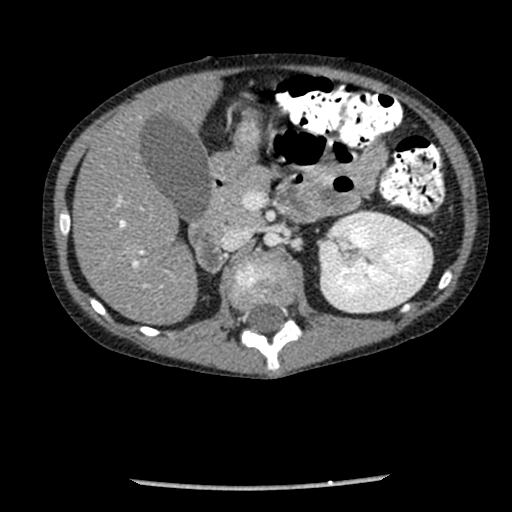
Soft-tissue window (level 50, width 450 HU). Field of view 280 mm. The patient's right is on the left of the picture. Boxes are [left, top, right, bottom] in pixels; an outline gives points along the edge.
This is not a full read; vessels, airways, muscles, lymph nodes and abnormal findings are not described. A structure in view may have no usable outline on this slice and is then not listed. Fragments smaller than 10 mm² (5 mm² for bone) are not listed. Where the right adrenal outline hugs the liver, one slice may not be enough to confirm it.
Axial CT image, girl, 9 years old.
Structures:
[{"structure": "liver", "location": ["outline 210,76 218,78 222,88 199,129 180,112 167,106 148,110 135,127 134,144 139,165 150,185 177,219 177,234 190,252 197,284 195,302 185,317 165,324 145,323 110,305 82,270 74,246 72,225 76,184 92,141 116,113 168,84"], "area": "area 58.7 cm²"},
{"structure": "gallbladder", "location": ["outline 158,108 167,108 184,118 207,153 213,177 213,199 207,216 199,223 188,222 174,211 151,184 140,162 136,139 138,125 146,114"], "area": "area 18.5 cm²"},
{"structure": "duodenum", "location": ["outline 215,176 228,181 221,191 220,205 216,222 222,263 216,271 210,272 202,267 198,262 196,253 188,237 188,228 191,225 199,225 203,223 209,217 215,200"], "area": "area 5.0 cm²"},
{"structure": "stomach", "location": ["outline 247,107 255,108 261,114 261,139 258,147 259,159 246,166 233,178 220,176 214,171 210,158 217,152 226,152 232,148 242,112"], "area": "area 6.0 cm²"},
{"structure": "pancreas", "location": ["outline 252,165 260,165 268,169 275,166 281,172 280,176 271,179 268,192 250,190 241,198 243,208 249,212 259,212 265,222 261,225 222,229 219,224 222,194 231,180 236,179 246,168"], "area": "area 6.5 cm²"},
{"structure": "vertebral canal", "location": ["[248, 304, 283, 331]"]},
{"structure": "large bowel", "location": ["outline 295,73 318,74 337,84 347,84 371,93 388,93 401,105 401,121 362,147 346,144 336,133 317,133 296,125 286,118 277,102 261,100 256,96", "outline 409,134 421,134 428,138 441,160 444,195 440,205 428,213 413,212 398,204 390,203 383,198 380,191 381,171 394,161 393,152 396,144"], "area": "area 31.1 cm²"},
{"structure": "small bowel", "location": ["outline 278,127 334,137 357,153 377,138 381,139 388,155 374,188 362,195 359,204 349,212 306,223 288,219 272,201 277,184 290,173 272,161 268,154 269,133"], "area": "area 24.2 cm²"},
{"structure": "left kidney", "location": ["outline 364,211 390,216 415,229 431,247 432,264 422,285 401,303 378,311 350,312 331,304 322,292 319,247 327,239 334,223"], "area": "area 27.3 cm²"},
{"structure": "bone", "location": ["[60, 214, 69, 233]", "[91, 300, 105, 314]", "[140, 327, 158, 335]", "[236, 265, 258, 286]", "outline 290,320 297,326 300,331 300,334 297,337 297,339 285,343 277,352 276,357 278,367 275,369 271,369 268,367 267,357 257,348 247,346 242,341 242,334 245,331 249,331 261,335 266,339 267,343 271,345 276,334 282,329 284,324", "[402, 304, 410, 311]", "[439, 272, 451, 288]"]},
{"structure": "body surface (skin)", "location": ["outline 264,52 337,56 373,66 423,93 463,127 481,159 489,205 487,252 475,284 450,317 423,335 376,353 273,379 201,373 145,361 102,346 66,312 46,270 42,248 42,202 46,176 58,148 69,132 97,106 149,74 210,56"]}]